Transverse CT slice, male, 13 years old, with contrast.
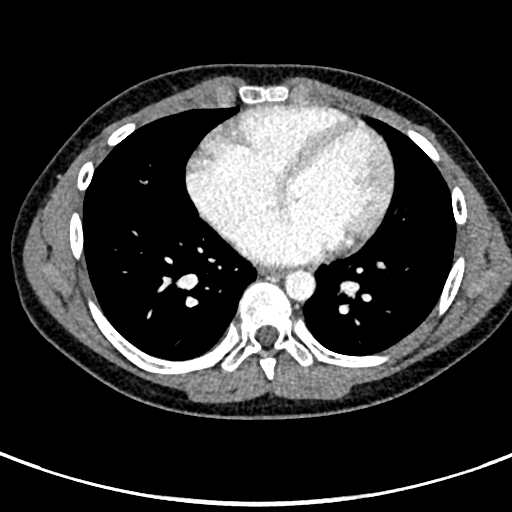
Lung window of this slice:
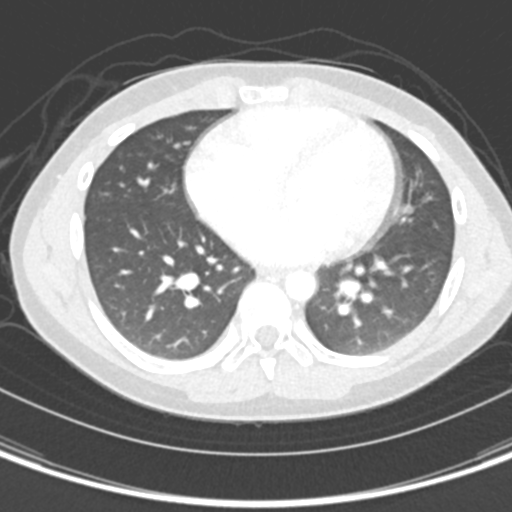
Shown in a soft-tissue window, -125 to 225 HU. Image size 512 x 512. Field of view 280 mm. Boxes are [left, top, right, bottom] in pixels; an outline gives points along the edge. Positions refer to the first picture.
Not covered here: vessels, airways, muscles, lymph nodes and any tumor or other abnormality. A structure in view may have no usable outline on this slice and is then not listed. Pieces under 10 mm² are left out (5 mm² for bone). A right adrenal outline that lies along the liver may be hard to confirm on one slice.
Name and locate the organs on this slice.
[{"structure": "right lung", "location": ["outline 227,108 232,113 210,127 197,140 185,160 183,187 196,217 246,262 255,275 241,291 235,312 210,347 184,359 153,355 129,341 114,326 98,300 84,250 86,193 98,167 137,130 161,118 190,110 with a hole 188,271 193,271 200,278 200,283 190,292 200,301 194,308 183,304 186,292 174,286 160,294 155,292 162,275 176,278 with a hole 151,305 154,311 147,320 145,314"]},
{"structure": "heart", "location": ["outline 275,103 311,103 341,110 368,125 384,140 393,168 391,195 377,227 353,253 303,267 252,263 202,216 190,196 186,186 186,165 204,137 244,110"]},
{"structure": "spinal canal", "location": ["outline 265,325 274,326 278,331 278,337 275,342 271,345 262,345 257,341 255,337 256,330 261,326"]},
{"structure": "esophagus", "location": ["[258, 267, 288, 279]"]},
{"structure": "left lung", "location": ["outline 374,121 386,124 407,137 437,169 449,191 455,239 451,265 441,291 430,311 414,328 382,349 364,354 340,353 324,346 315,337 306,322 304,307 318,288 316,272 321,266 347,260 367,249 384,221 398,214 395,156 388,139 373,124 with a hole 376,259 381,259 387,269 375,270 with a hole 343,279 354,279 362,291 372,295 368,303 357,298 351,311 344,316 337,312 337,305 346,300 344,296 337,295 338,284"]},
{"structure": "skeleton", "location": ["outline 75,213 79,218 82,232 82,247 78,257 76,257 72,251 69,237 70,221", "[78, 162, 93, 189]", "outline 90,302 126,341 145,354 161,360 183,362 204,356 213,351 223,341 231,325 235,328 238,339 217,361 207,367 177,374 151,372 128,359 104,335 92,315 89,306", "[108, 124, 134, 145]", "outline 258,283 274,285 284,294 290,309 288,316 291,322 290,335 311,356 311,363 308,365 302,365 284,347 276,348 274,346 280,332 274,325 267,323 260,325 254,332 254,339 260,345 256,352 247,355 231,371 222,366 242,342 241,301 246,291", "outline 279,86 287,90 286,97 283,99 263,100 248,103 244,101 240,96 240,89 242,87 249,87 254,89 262,87 265,89 269,87", "[260, 358, 275, 378]", "outline 300,320 312,337 324,348 332,352 345,356 378,356 384,357 386,359 376,365 362,367 341,366 322,361 314,354 296,333 294,327", "outline 411,130 424,137 433,146 437,152 438,159 435,160 430,157 410,137 408,132", "outline 460,258 462,258 464,262 464,269 461,280 450,304 442,313 440,313 440,300 444,286 452,268", "outline 457,187 464,197 466,207 466,217 462,223 458,223 456,221 452,205 452,193 454,189"]},
{"structure": "outer skin contour", "location": ["outline 224,62 289,62 339,68 397,88 436,112 461,137 510,202 510,318 468,355 404,395 356,411 304,419 210,419 159,409 111,389 51,345 28,318 12,269 12,232 28,191 70,135 97,108 117,94 170,70"]}]